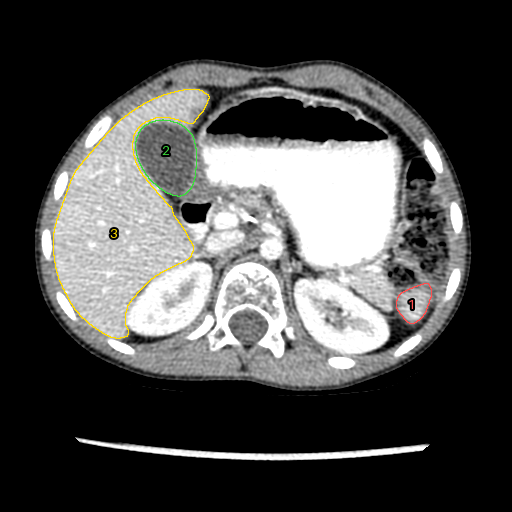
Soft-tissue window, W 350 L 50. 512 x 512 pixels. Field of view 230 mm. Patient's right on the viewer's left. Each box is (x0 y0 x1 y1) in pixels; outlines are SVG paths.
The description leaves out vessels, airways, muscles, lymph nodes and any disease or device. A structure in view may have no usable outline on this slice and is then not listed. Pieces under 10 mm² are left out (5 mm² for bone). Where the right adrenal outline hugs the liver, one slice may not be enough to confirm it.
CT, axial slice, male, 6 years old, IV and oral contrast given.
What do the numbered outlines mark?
1: spleen
2: gallbladder
3: liver
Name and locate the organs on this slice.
| Label | Position |
|---|---|
| Spinal canal | (229 310 266 343) |
| Liver | outline M183 89H199L209 96L195 121L187 123L169 117L146 121L135 132L132 148L140 171L171 206L193 245V251L185 261L152 278L131 300L125 313L127 336L110 337L79 315L62 288L53 255L56 219L75 170L105 134L143 103Z |
| Gallbladder | outline M162 119L184 126L192 134L195 143L194 181L191 188L180 196L167 193L153 183L145 174L136 155L135 141L140 129L149 122Z |
| Spleen | (396 283 431 323) |
| Stomach | outline M265 93L291 94L351 110L376 122L390 135L401 154L402 170L395 230L389 246L380 256L350 269H314L299 257L288 223L268 192L219 191L205 182L197 156V141L203 124L226 104Z |
| Pancreas | (350 272 392 311) |
| Duodenum | (179 196 216 244) |
| Large intestine | outline M418 154L428 161L439 186L451 236L452 256L442 285L424 280L398 289L388 279L386 264L398 237L406 165Z |
| Right adrenal gland | (197 254 217 259) |
| Left adrenal gland | (291 259 301 272) |
| Right kidney | outline M195 262L207 263L213 271L209 295L197 316L185 327L165 335L150 336L133 331L128 325L127 315L143 289L165 272Z |
| Left kidney | outline M300 278L328 279L357 295L387 321L389 336L386 342L376 349L359 354L342 352L317 342L307 332L294 304V283Z |
| Skeleton | (41 229 52 259); (54 172 68 199); (56 292 76 319); (85 117 110 147); (108 339 134 354); (188 315 213 339); outline M246 262L262 265L277 280L286 316L285 326L292 329L293 335L290 337L285 328L279 332L283 341V353L279 357L258 343L268 330V321L260 312L247 306L234 312L227 324L238 343H227L217 349H211L208 335L217 323L215 306L221 285L235 266Z; (328 356 354 369); (394 335 421 356); (424 140 442 172); (445 268 460 299); (450 202 462 233) |
| Outer skin contour | outline M191 59L258 66L306 60L342 62L388 86L429 125L443 147L463 193L469 219L471 257L467 284L457 310L440 335L416 358L369 381L327 391H293L237 381H167L141 376L100 359L78 344L58 323L43 297L34 253L38 210L56 166L82 129L110 102L154 72Z |